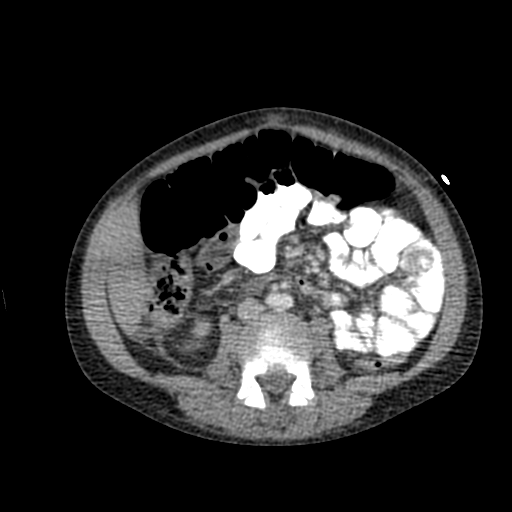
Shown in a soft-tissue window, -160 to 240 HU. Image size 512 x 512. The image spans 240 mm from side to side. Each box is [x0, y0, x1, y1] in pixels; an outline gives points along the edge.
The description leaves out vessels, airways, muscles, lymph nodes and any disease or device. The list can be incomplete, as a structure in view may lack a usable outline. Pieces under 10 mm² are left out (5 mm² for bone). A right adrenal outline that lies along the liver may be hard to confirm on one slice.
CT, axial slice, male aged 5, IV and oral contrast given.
Anatomy:
- Liver: outline 133,194 136,197 138,227 146,258 148,296 139,327 134,334 129,334 120,327 110,305 105,286 105,266 112,228 121,208
- Small intestine: outline 291,182 306,184 349,204 390,210 417,223 421,232 435,243 443,265 443,300 433,327 414,350 406,353 339,351 334,345 335,325 329,313 348,308 350,296 345,291 323,285 307,274 283,269 257,272 235,260 216,271 202,266 198,255 203,247 239,223 259,193
- Large intestine: outline 260,128 285,130 293,136 305,134 317,146 324,145 333,152 341,151 377,162 391,172 396,188 389,197 371,202 348,201 298,180 258,191 237,222 203,241 191,263 194,288 189,307 174,326 158,327 149,314 151,268 141,228 140,206 145,187 152,179 163,177 182,162 211,154; [350, 354, 405, 375]
- Right kidney: [191, 320, 211, 340]
- Skeleton: outline 266,345 289,350 295,357 298,357 299,361 307,363 313,397 305,405 290,404 291,388 297,377 289,372 284,364 279,362 269,364 263,373 258,373 254,376 263,396 264,407 247,405 244,402 244,397 241,399 238,397 237,394 242,385 242,374 246,362 251,361 253,356 260,351 261,347
- Outer skin contour: outline 274,107 313,110 355,123 394,143 431,173 457,210 475,253 482,293 481,331 469,366 452,385 383,423 319,443 241,445 173,429 97,388 82,371 70,344 64,306 65,281 72,249 84,222 102,195 125,172 157,149 197,128 241,112